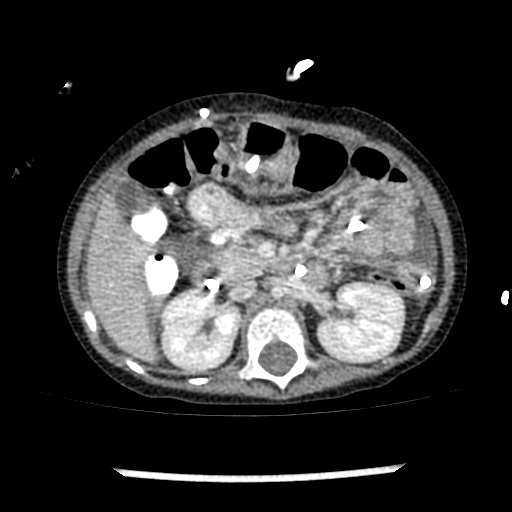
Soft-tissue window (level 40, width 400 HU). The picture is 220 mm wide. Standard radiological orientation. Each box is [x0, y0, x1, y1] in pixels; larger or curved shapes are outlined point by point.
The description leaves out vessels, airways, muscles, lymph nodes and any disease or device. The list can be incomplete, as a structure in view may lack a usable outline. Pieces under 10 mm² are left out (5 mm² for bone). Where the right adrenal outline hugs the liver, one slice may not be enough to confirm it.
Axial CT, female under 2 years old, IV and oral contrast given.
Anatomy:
Spinal canal: [259, 342, 295, 375]
Liver: outline 106,194 110,195 114,209 141,245 140,282 145,289 147,326 159,355 153,363 129,354 111,339 90,298 88,250
Gallbladder: [113, 179, 143, 212]
Stomach: outline 251,118 264,119 282,125 288,130 293,140 294,152 288,180 285,184 271,181 262,174 249,183 243,179 238,171 236,166 237,144 244,124
Pancreas: [216, 245, 261, 276]
Duodenum: [190, 254, 242, 294]
Small intestine: outline 359,144 374,145 389,153 402,166 413,185 419,204 414,214 416,247 411,260 422,262 429,268 417,283 389,270 366,266 352,267 324,287 313,287 293,274 292,270 299,262 320,254 318,244 335,218 332,213 314,218 288,240 257,230 244,244 217,245 205,238 201,225 186,205 187,197 195,186 212,183 263,212 298,215 318,208 327,210 340,194 355,185 350,159 352,150
Large intestine: outline 205,122 219,130 223,144 233,157 235,170 245,184 268,182 286,186 296,152 295,137 308,130 346,143 349,152 347,170 335,185 322,194 255,197 235,185 208,176 175,194 171,207 161,209 168,223 160,240 177,262 178,276 159,315 154,318 148,311 147,289 141,280 143,245 128,227 132,215 144,208 144,193 140,185 119,167 158,138; outline 371,271 376,271 408,280 414,284 415,292 410,296 400,295 390,286 382,283 376,283 368,279 366,275
Right kidney: outline 191,289 199,289 204,294 213,296 215,303 229,301 240,312 240,323 229,355 221,364 209,369 183,369 166,357 162,347 162,313 176,296
Left kidney: outline 351,282 386,286 404,304 403,328 396,347 388,355 366,363 352,363 333,357 318,339 318,326 323,320 344,320 356,315 349,304 336,298 337,290
Bones: [86, 313, 95, 329]; [129, 362, 141, 371]; [188, 379, 205, 383]; outline 266,310 282,310 293,318 300,330 299,333 303,340 303,352 309,362 300,373 293,376 282,388 270,379 260,377 246,379 239,375 239,372 248,362 247,334 249,326 260,313 with a hole 273,341 286,343 296,354 292,367 282,376 269,373 258,361 262,348
Skin surface: outline 221,94 255,94 283,102 313,105 321,111 346,107 363,112 380,120 412,144 435,169 461,219 467,271 453,322 442,343 425,360 383,385 340,397 281,404 220,404 143,395 112,378 87,353 64,310 56,269 62,225 74,195 97,160 131,128 153,114 188,99